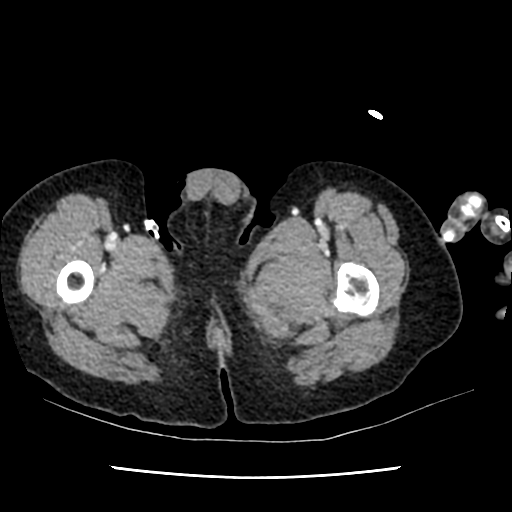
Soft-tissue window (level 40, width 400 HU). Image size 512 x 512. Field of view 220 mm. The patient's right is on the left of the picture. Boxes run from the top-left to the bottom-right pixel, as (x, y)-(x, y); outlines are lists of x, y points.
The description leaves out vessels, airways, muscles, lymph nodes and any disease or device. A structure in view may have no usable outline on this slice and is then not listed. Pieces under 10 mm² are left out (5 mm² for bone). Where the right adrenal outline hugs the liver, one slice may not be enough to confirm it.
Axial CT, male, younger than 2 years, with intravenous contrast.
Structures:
The gonad (testis) is at (186, 168)-(241, 205); 3.0 cm². Bones: (56, 260)-(94, 303); (333, 262)-(379, 315); (443, 231)-(453, 240); (462, 197)-(480, 215); (495, 216)-(509, 231). Skin surface at outline (98, 160) (119, 160) (136, 169) (145, 188) (145, 223) (167, 248) (172, 244) (171, 211) (186, 183) (183, 180) (185, 174) (205, 166) (228, 172) (249, 188) (257, 203) (253, 222) (262, 226) (268, 226) (274, 219) (269, 205) (278, 187) (291, 172) (312, 162) (345, 162) (372, 170) (404, 190) (432, 216) (444, 213) (460, 197) (475, 194) (510, 216) (510, 241) (506, 244) (510, 273) (506, 269) (506, 253) (498, 243) (482, 235) (468, 235) (461, 239) (453, 251) (462, 300) (461, 315) (454, 331) (392, 391) (349, 411) (287, 425) (227, 421) (209, 429) (168, 427) (102, 413) (63, 397) (26, 364) (1, 306) (4, 299) (0, 271) (1, 214) (41, 180) (67, 168).